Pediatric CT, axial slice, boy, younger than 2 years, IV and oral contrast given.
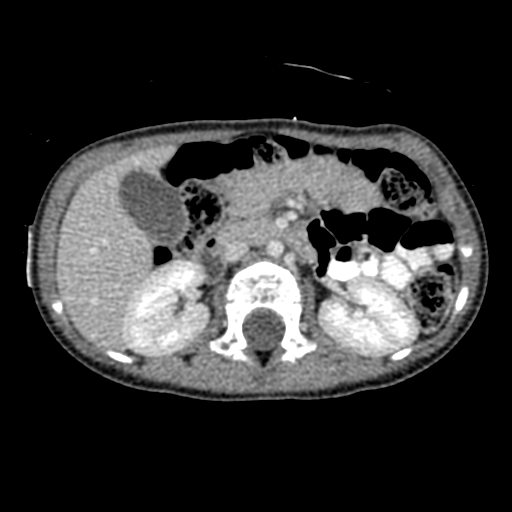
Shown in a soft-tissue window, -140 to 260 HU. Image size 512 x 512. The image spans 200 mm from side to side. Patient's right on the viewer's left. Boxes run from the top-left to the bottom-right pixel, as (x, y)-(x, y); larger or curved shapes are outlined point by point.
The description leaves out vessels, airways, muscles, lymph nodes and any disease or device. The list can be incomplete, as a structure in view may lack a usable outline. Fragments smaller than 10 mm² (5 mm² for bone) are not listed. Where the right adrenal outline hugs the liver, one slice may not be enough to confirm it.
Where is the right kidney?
Outline (175, 260) (203, 265) (205, 280) (179, 295) (173, 313) (202, 303) (209, 313) (207, 324) (191, 342) (175, 353) (160, 357) (140, 355) (127, 347) (123, 340) (128, 305) (137, 287) (152, 271); 9.0 cm².
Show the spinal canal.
At (242, 307)-(285, 350).
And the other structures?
- Liver: outline (167, 144) (176, 144) (177, 147) (166, 161) (158, 166) (134, 165) (117, 182) (119, 208) (149, 243) (152, 262) (125, 305) (121, 321) (123, 349) (96, 345) (74, 326) (58, 290) (57, 252) (64, 214) (77, 188) (89, 175) (127, 154); 18.9 cm²
- Gallbladder: outline (138, 166) (153, 168) (161, 180) (177, 192) (185, 215) (185, 229) (181, 236) (171, 243) (156, 243) (150, 240) (135, 226) (120, 205) (119, 181) (125, 173); 5.7 cm²
- Large intestine: outline (258, 132) (284, 133) (335, 147) (385, 146) (400, 149) (418, 161) (431, 176) (436, 192) (434, 212) (430, 217) (421, 219) (392, 209) (386, 205) (381, 191) (358, 169) (342, 163) (332, 154) (309, 155) (209, 180) (208, 183) (225, 196) (230, 211) (228, 224) (209, 234) (199, 244) (195, 256) (200, 261) (174, 258) (152, 269) (152, 245) (176, 243) (187, 227) (186, 210) (180, 194) (158, 173) (179, 143) (202, 139) (228, 140); outline (446, 260) (452, 261) (457, 271) (457, 292) (443, 325) (435, 333) (426, 335) (421, 332) (418, 320) (406, 300) (406, 288) (418, 270); 23.8 cm²
- Duodenum: outline (222, 229) (225, 229) (225, 232) (232, 239) (232, 241) (224, 249) (225, 271) (223, 277) (218, 281) (210, 282) (206, 277) (206, 267) (197, 254) (203, 242) (208, 237); (246, 224)-(295, 246); 2.6 cm²
- Small intestine: outline (327, 156) (357, 171) (378, 190) (387, 208) (416, 220) (438, 216) (446, 218) (455, 236) (455, 251) (446, 258) (418, 267) (402, 293) (385, 280) (368, 274) (356, 274) (344, 282) (322, 281) (295, 247) (293, 224) (309, 216) (306, 195) (287, 196) (278, 201) (269, 213) (233, 219) (227, 195) (212, 182) (235, 173); 24.6 cm²
- Pancreas: (227, 216)-(270, 239); 1.2 cm²
- Left kidney: outline (355, 277) (380, 280) (403, 300) (417, 324) (417, 334) (411, 342) (383, 355) (365, 357) (345, 350) (325, 332) (318, 320) (318, 310) (324, 300) (337, 300) (356, 316) (364, 311) (363, 306) (347, 296) (347, 281); 8.3 cm²
- Bones: (108, 351)-(131, 362); outline (261, 261) (288, 270) (299, 290) (299, 333) (308, 343) (315, 344) (315, 348) (296, 357) (292, 362) (282, 359) (287, 351) (281, 345) (286, 325) (282, 316) (270, 307) (255, 307) (243, 319) (241, 331) (246, 346) (241, 351) (246, 357) (245, 360) (234, 359) (231, 355) (219, 353) (210, 347) (210, 343) (221, 338) (228, 329) (226, 305) (233, 300) (226, 295) (233, 278) (241, 270); (392, 348)-(410, 359); (455, 287)-(467, 310)
- Skin surface: outline (268, 119) (351, 126) (398, 125) (419, 133) (440, 150) (460, 176) (477, 208) (487, 245) (486, 288) (477, 315) (465, 334) (438, 361) (408, 379) (379, 389) (326, 399) (211, 401) (188, 398) (122, 385) (80, 363) (46, 326) (34, 301) (26, 272) (30, 226) (42, 194) (57, 169) (87, 144) (135, 128) (174, 122)